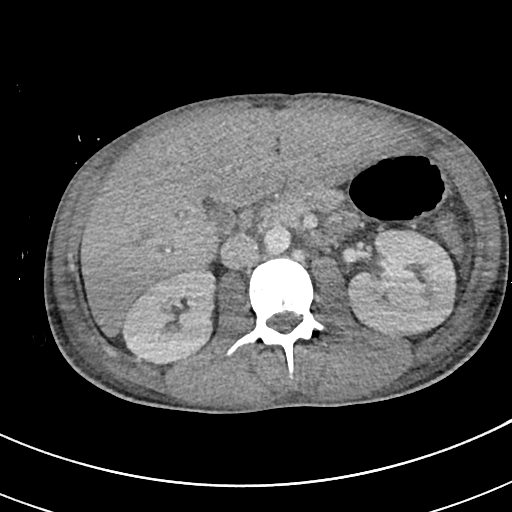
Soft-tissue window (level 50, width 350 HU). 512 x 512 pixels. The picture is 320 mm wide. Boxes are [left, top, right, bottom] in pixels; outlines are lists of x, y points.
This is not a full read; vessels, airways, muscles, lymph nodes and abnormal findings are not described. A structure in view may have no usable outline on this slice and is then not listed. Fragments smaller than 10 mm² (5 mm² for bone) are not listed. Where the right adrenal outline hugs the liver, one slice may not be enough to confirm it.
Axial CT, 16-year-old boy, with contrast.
Outlined structures:
| Organ or tissue | Where |
|---|---|
| Liver | outline 255,108 318,109 386,119 411,129 427,142 428,147 376,157 339,185 314,185 286,192 276,190 243,207 232,207 215,201 211,196 204,197 201,203 217,244 211,261 203,269 173,273 150,283 126,309 119,332 114,336 106,335 90,308 81,268 83,234 106,174 130,147 159,130 204,116 |
| Right kidney | outline 192,271 206,271 214,278 209,338 194,354 177,361 156,363 138,357 130,350 123,335 124,319 129,309 156,282 |
| Gallbladder | [210, 204, 234, 231] |
| Pancreas | outline 313,187 337,188 343,192 344,199 338,207 330,211 306,211 299,220 303,231 282,223 268,227 264,227 261,224 259,211 263,206 273,203 285,194 |
| Small intestine | outline 343,210 354,212 360,217 358,226 349,235 337,243 323,248 316,249 304,245 302,240 308,232 317,230 322,226 328,216 335,212 |
| Stomach | outline 408,152 426,154 442,166 449,183 444,202 427,217 408,223 378,222 362,215 346,196 350,178 375,160 |
| Left kidney | outline 386,230 421,234 437,244 451,261 455,275 453,306 448,317 431,329 406,336 386,335 367,325 352,307 349,294 351,279 359,272 375,278 385,271 375,241 |
| Large intestine | outline 446,209 451,210 454,213 463,240 464,248 461,263 456,259 447,247 436,229 437,214 438,212 |
| Skeleton | outline 278,258 298,263 307,273 313,293 309,312 322,326 321,329 314,327 307,339 298,337 293,342 291,372 283,346 266,344 260,337 252,342 243,343 228,353 238,340 256,326 257,315 249,295 254,270 259,265 with a hole 286,310 303,315 303,320 290,333 281,334 265,324 266,319 272,314 |
| Outer skin contour | outline 258,92 330,92 402,108 449,130 471,150 487,171 501,199 506,232 510,236 503,302 482,344 440,381 401,397 371,403 203,413 142,405 117,397 84,378 57,347 50,335 46,316 44,262 58,204 79,168 104,145 163,112 209,98 |